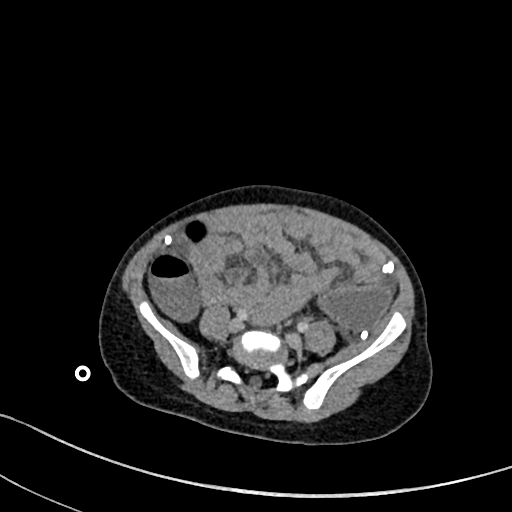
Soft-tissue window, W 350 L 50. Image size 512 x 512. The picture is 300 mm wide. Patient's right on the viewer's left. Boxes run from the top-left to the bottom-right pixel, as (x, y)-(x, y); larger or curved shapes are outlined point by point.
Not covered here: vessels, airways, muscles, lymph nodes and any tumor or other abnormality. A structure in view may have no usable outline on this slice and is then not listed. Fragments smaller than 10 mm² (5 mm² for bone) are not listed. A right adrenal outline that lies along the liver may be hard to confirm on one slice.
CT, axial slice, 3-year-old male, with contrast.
Anatomy:
| Label | Position |
|---|---|
| Large intestine | outline (194, 218) (200, 218) (209, 231) (201, 241) (190, 247) (186, 259) (199, 292) (201, 305) (194, 319) (181, 323) (164, 314) (153, 301) (148, 288) (147, 269) (156, 249) (162, 244) (169, 245) (174, 239) (173, 234); outline (367, 283) (380, 283) (387, 286) (392, 292) (390, 303) (381, 319) (371, 328) (364, 339) (347, 340) (340, 333) (337, 321) (317, 305) (316, 299) (336, 288) |
| Small intestine | outline (277, 209) (297, 210) (374, 242) (387, 256) (381, 271) (395, 274) (396, 292) (381, 281) (338, 285) (315, 294) (286, 319) (263, 327) (249, 324) (244, 308) (234, 310) (225, 303) (204, 306) (188, 259) (192, 247) (211, 232) (202, 216) (255, 214) |
| Bones | outline (143, 303) (145, 303) (149, 307) (155, 318) (164, 328) (194, 349) (197, 355) (197, 375) (191, 377) (185, 372) (180, 357) (172, 344) (142, 314) (140, 306); (219, 368)-(239, 382); (242, 332)-(279, 350); outline (276, 365) (282, 367) (283, 371) (291, 382) (290, 388) (285, 391) (282, 391) (277, 387) (279, 379) (272, 370) (272, 367); (297, 375)-(306, 384); outline (396, 313) (402, 317) (405, 323) (405, 326) (401, 332) (387, 345) (342, 372) (332, 382) (319, 406) (309, 408) (304, 402) (304, 397) (307, 391) (320, 376) (330, 368) (346, 362) (365, 351) (381, 335) |
| Skin surface | outline (255, 184) (286, 186) (344, 200) (374, 219) (411, 261) (425, 296) (432, 377) (422, 406) (391, 433) (350, 445) (296, 445) (245, 437) (141, 405) (119, 389) (106, 369) (98, 340) (100, 312) (112, 275) (131, 244) (158, 220) (195, 200) (222, 190) |